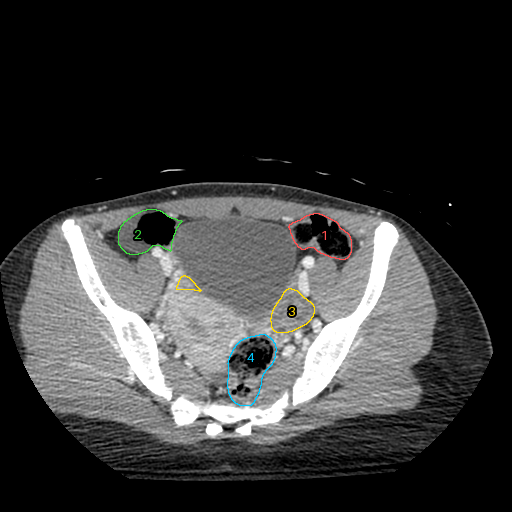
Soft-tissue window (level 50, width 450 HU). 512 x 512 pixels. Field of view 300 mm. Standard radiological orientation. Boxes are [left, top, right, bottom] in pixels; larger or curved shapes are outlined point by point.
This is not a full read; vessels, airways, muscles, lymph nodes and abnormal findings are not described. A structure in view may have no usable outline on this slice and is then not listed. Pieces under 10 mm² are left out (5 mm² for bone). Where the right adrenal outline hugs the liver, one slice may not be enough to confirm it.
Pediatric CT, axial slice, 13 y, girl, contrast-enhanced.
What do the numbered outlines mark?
1: large intestine
2: small intestine
3: gonads (ovaries)
4: rectum
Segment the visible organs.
- Small intestine: [118, 209, 182, 254]; about 7.2 cm² on this slice
- Large intestine: [288, 213, 351, 259]; about 6.9 cm² on this slice
- Urinary bladder: outline 226,217 283,226 295,249 294,264 283,290 275,303 256,319 208,295 174,254 174,240 184,224 194,220 214,222; about 30.6 cm² on this slice
- Rectum: outline 259,334 265,334 273,340 276,347 275,357 262,376 259,392 254,402 251,405 239,405 231,399 228,393 228,359 233,348 240,340; about 8.7 cm² on this slice
- Uterus and cervix: outline 177,291 199,292 231,306 253,322 269,312 270,330 275,334 289,335 279,344 268,333 245,335 229,352 226,361 227,375 224,378 209,377 185,356 168,327 167,306 170,297; about 18.0 cm² on this slice
- Gonads (ovaries): [176, 275, 201, 291]; [270, 288, 314, 332]; about 5.7 cm² on this slice
- Skeleton: outline 68,219 72,219 79,226 99,278 110,297 120,307 136,313 152,329 160,356 158,365 164,376 164,383 171,389 169,400 155,394 140,380 132,358 116,339 109,321 85,292 69,244 61,229 62,224; outline 285,392 288,395 288,404 282,409 283,415 280,419 275,423 253,424 248,435 241,435 236,429 248,423 251,420 249,418 243,418 233,422 222,422 202,411 191,423 178,425 171,409 172,403 182,395 190,402 200,406 212,404 224,406 232,405 237,408 258,407 263,410 278,400; [206, 423, 222, 436]; outline 384,221 397,230 398,238 390,254 382,292 360,324 346,350 346,356 330,381 313,397 293,405 293,386 304,371 305,357 318,335 330,322 351,314 361,301 369,278 374,232
- Outer skin contour: outline 190,182 286,184 374,206 408,222 446,260 475,299 491,339 492,351 471,394 427,446 386,473 257,481 133,479 96,456 64,426 34,384 16,346 1,289 1,261 23,236 57,212 81,204